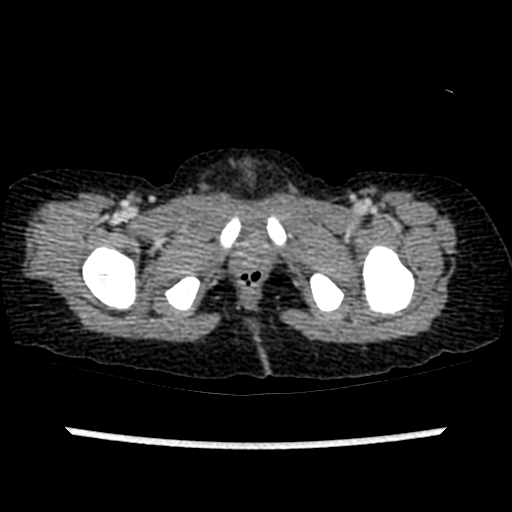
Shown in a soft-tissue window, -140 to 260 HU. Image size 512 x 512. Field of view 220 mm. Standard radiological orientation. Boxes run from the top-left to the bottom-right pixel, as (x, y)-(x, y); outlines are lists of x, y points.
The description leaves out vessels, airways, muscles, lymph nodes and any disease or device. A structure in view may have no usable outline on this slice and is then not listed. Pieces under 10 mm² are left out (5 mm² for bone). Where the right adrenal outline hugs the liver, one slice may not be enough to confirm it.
Axial CT image, 2-year-old boy, with intravenous and oral contrast.
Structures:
The rectum is at outline (256, 267) (262, 267) (265, 270) (265, 276) (259, 288) (259, 299) (256, 306) (253, 309) (245, 309) (239, 300) (239, 294) (234, 279) (234, 273) (238, 270) (248, 270); area 1.8 cm². Prostate gland at outline (252, 241) (263, 244) (268, 247) (273, 255) (273, 261) (267, 264) (257, 264) (249, 267) (232, 267) (230, 265) (230, 261) (235, 249) (241, 244) (245, 244); area 1.6 cm². Upper right femur: outline (98, 246) (121, 252) (134, 263) (135, 293) (131, 305) (125, 309) (117, 309) (104, 303) (89, 289) (83, 280) (83, 264); area 4.8 cm². The upper left femur is at outline (376, 246) (383, 246) (394, 251) (398, 256) (399, 262) (410, 272) (414, 280) (408, 302) (397, 311) (377, 312) (368, 301) (363, 271) (368, 254); area 4.8 cm². Remaining bones: outline (189, 276) (196, 278) (199, 282) (199, 285) (191, 305) (187, 309) (181, 310) (174, 307) (168, 301) (165, 293) (181, 280); (220, 218)-(240, 247); (267, 217)-(286, 245); outline (317, 273) (328, 278) (343, 294) (340, 304) (335, 309) (330, 311) (324, 311) (317, 306) (310, 285) (310, 279) (314, 274). Body surface (skin): outline (222, 148) (276, 150) (329, 181) (340, 181) (369, 171) (390, 171) (434, 174) (462, 185) (480, 202) (510, 245) (510, 303) (495, 336) (478, 349) (447, 355) (415, 367) (362, 378) (320, 381) (250, 377) (192, 379) (64, 357) (27, 345) (15, 335) (1, 303) (0, 240) (1, 208) (17, 182) (35, 172) (58, 168) (118, 172) (157, 181) (170, 176) (191, 157).